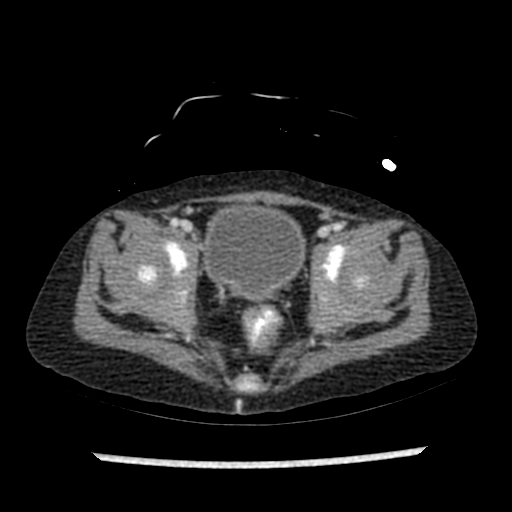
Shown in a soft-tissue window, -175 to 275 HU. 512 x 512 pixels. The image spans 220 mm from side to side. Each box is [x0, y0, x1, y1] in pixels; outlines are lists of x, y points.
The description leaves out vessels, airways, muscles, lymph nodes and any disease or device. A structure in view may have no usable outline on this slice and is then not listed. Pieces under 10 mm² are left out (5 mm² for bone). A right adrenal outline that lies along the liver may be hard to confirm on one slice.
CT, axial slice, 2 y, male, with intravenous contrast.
On this slice:
Bladder: outline 233,205 280,210 298,224 303,235 305,253 300,268 282,288 265,299 250,299 225,289 212,279 206,268 204,244 209,220 216,211. Rectum at [242, 304, 283, 354]. The head of the right femur is at [136, 264, 156, 283]. The head of the left femur is at [352, 274, 370, 288]. Remaining bones at [166, 242, 186, 273]; [323, 245, 344, 280]. The body surface (skin) is at outline 270,169 294,172 370,196 407,214 432,234 453,258 473,304 476,333 468,353 443,371 363,395 281,413 241,417 200,413 105,393 68,379 35,358 27,340 27,324 33,304 59,252 89,219 127,196 185,178.